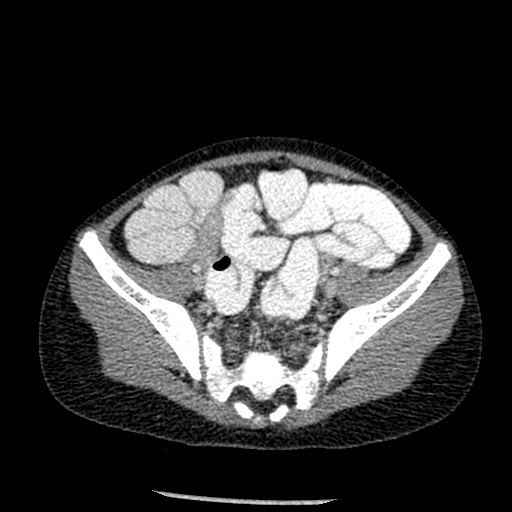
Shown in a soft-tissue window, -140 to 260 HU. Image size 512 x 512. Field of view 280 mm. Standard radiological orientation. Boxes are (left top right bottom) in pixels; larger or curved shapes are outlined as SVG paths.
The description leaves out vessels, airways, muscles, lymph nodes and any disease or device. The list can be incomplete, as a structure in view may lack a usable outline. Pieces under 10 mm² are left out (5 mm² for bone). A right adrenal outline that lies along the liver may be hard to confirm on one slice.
CT, axial slice, 8 y, girl, IV and oral contrast given.
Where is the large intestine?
Outline M321 254H328L337 260L336 263L329 270L330 279L327 285L323 288H321Z; about 1.1 cm² on this slice.
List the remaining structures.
- Small intestine: outline M289 165L310 174L361 182L385 194L406 218L411 229V240L403 255L393 264L379 268L325 252L320 258V274L308 312L300 318H278L261 311V285L254 291L244 311L235 315L224 314L206 301L202 276L197 269L144 264L127 250L124 226L157 187L173 184L196 170H218L227 177Z; about 86.5 cm² on this slice
- Skeleton: outline M92 231L107 254L128 277L150 294L177 303L186 311L198 340L201 374L198 379L190 374L147 316L118 295L100 275L80 245L85 233Z; outline M205 335L219 347L221 365L227 371L241 366L247 356L256 352L273 356L293 375L305 367L314 350L321 344V361L313 370L318 377L317 389L314 387L309 392L314 395L309 401L310 405L306 409L296 407L297 393L289 383L277 387L267 399L256 398L247 386L238 383L232 387L225 400H218L212 395L207 383L209 368L203 355Z; (234 403 252 417); (270 405 288 420); outline M438 243L447 247L450 256L428 286L412 304L379 328L376 334L370 336L336 373L327 379L325 377L327 345L336 322L350 309L372 304L391 293L422 265Z
- Outer skin contour: outline M246 136L309 139L353 154L399 184L452 237L465 261L478 299L482 348L478 370L469 391L446 417L405 437L363 447L269 452L194 447L113 429L70 412L54 398L42 375L38 326L48 280L70 236L97 209L169 161L208 144Z